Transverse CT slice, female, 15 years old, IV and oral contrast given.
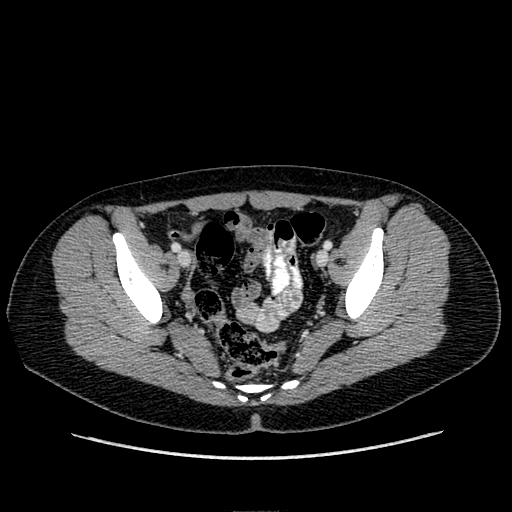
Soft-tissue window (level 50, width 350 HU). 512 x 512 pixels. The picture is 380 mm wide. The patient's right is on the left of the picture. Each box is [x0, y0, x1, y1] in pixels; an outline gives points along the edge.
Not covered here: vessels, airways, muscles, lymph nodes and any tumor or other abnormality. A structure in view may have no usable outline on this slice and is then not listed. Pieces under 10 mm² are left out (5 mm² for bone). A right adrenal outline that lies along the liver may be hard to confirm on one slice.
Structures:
Small intestine: outline 226,209 243,212 250,218 251,224 259,228 265,228 270,221 284,218 292,230 302,280 302,302 281,319 277,329 272,332 265,333 253,325 247,325 235,315 231,294 245,278 254,278 261,283 258,303 271,294 271,289 262,266 244,270 246,251 222,220 222,213
Large intestine: outline 211,219 219,222 235,241 233,255 221,279 223,301 228,313 260,339 285,342 283,356 276,365 237,383 228,383 224,379 225,372 233,363 204,328 194,300 194,258 191,249 202,227; [289, 209, 326, 245]
Bones: outline 116,233 120,233 124,237 128,249 138,267 159,294 162,303 162,313 160,318 154,323 150,322 139,312 121,284 116,261 116,248 112,239; [213, 382, 224, 387]; [237, 384, 270, 392]; [238, 396, 247, 401]; [261, 394, 270, 400]; [282, 380, 298, 388]; outline 376,228 380,228 383,231 383,272 381,283 367,307 356,318 352,318 346,310 345,294 349,283 368,252 371,236
Skin surface: outline 263,164 311,166 384,178 412,188 453,215 481,248 497,283 501,317 497,337 489,352 466,371 384,413 349,425 305,433 215,435 139,423 92,405 27,367 8,318 8,299 24,255 55,218 82,199 114,186 191,170